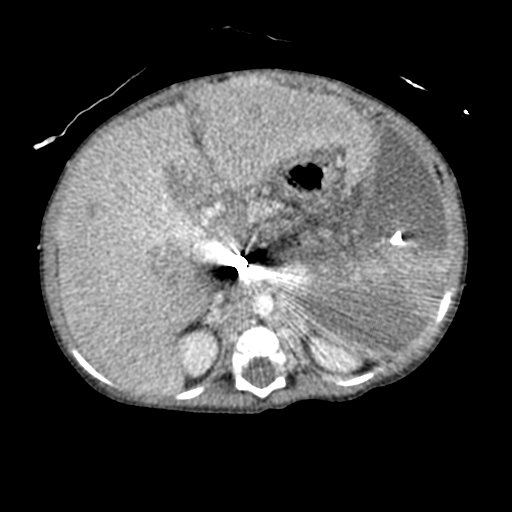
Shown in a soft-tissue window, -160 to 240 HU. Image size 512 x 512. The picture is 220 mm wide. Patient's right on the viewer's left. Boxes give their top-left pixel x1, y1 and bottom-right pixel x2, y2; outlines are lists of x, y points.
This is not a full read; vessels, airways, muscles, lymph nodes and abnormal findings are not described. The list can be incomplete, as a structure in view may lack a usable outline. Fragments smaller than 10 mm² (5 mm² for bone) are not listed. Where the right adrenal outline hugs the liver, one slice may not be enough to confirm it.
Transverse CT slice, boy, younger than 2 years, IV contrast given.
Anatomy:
Spinal canal at outline [257, 359, 267, 361, 275, 369, 275, 375, 273, 379, 263, 388, 256, 386, 244, 377, 244, 372, 248, 365]. Liver at outline [243, 74, 261, 76, 294, 89, 332, 94, 348, 102, 375, 133, 369, 164, 363, 178, 349, 185, 346, 183, 347, 148, 340, 143, 319, 144, 291, 152, 261, 183, 248, 189, 214, 195, 200, 181, 185, 185, 185, 206, 204, 229, 206, 238, 198, 248, 179, 251, 177, 272, 181, 284, 187, 290, 202, 295, 208, 306, 176, 335, 175, 354, 183, 379, 181, 390, 171, 395, 143, 393, 98, 370, 70, 331, 62, 306, 57, 267, 57, 230, 62, 201, 80, 161, 100, 138, 144, 114, 181, 100, 200, 87, 219, 84]; 86.0 cm². Spleen at outline [379, 115, 387, 117, 400, 128, 435, 171, 449, 209, 451, 253, 439, 302, 423, 332, 395, 357, 370, 361, 316, 330, 295, 309, 286, 290, 286, 258, 292, 250, 332, 239, 342, 228, 370, 168, 377, 136, 370, 121]; 44.9 cm². Stomach: outline [309, 154, 321, 154, 331, 160, 334, 167, 333, 184, 329, 194, 324, 199, 309, 203, 297, 202, 289, 198, 280, 186, 279, 173, 281, 168, 289, 161]; 4.2 cm². Pancreas: outline [259, 196, 281, 200, 285, 205, 280, 211, 269, 219, 261, 223, 251, 223, 247, 220, 246, 211, 250, 202, 254, 198]; 1.4 cm². Duodenum at x1=193 y1=183 x2=204 y2=193. Left adrenal gland at x1=298 y1=323 x2=308 y2=339. Right kidney: outline [202, 328, 207, 328, 210, 330, 217, 339, 218, 353, 212, 365, 202, 375, 190, 377, 186, 375, 182, 369, 178, 356, 177, 345, 182, 336]; 2.9 cm². Left kidney at outline [312, 335, 323, 338, 355, 354, 363, 360, 363, 364, 357, 369, 347, 373, 332, 371, 322, 367, 315, 360, 310, 351, 309, 338]; 2.3 cm². Bones at outline [73, 350, 75, 350, 109, 383, 101, 380, 90, 373, 78, 361, 73, 353]; x1=177 y1=387 x2=202 y2=399; outline [260, 326, 275, 334, 278, 340, 278, 348, 276, 352, 278, 353, 281, 351, 285, 356, 284, 361, 280, 365, 266, 355, 255, 355, 241, 367, 239, 373, 241, 377, 257, 388, 267, 387, 278, 377, 281, 376, 284, 379, 285, 384, 283, 386, 276, 387, 263, 397, 247, 389, 237, 388, 236, 374, 232, 362, 234, 353, 238, 351, 236, 347, 238, 339, 247, 330]; x1=337 y1=373 x2=372 y2=386; x1=436 y1=292 x2=451 y2=321. The skin surface is at outline [254, 68, 297, 70, 345, 82, 399, 111, 433, 142, 457, 181, 467, 224, 467, 268, 455, 314, 438, 344, 415, 369, 396, 381, 350, 399, 303, 401, 254, 413, 176, 411, 114, 400, 92, 387, 72, 366, 58, 345, 46, 315, 40, 287, 38, 244, 49, 197, 74, 150, 91, 131, 117, 111, 183, 80].